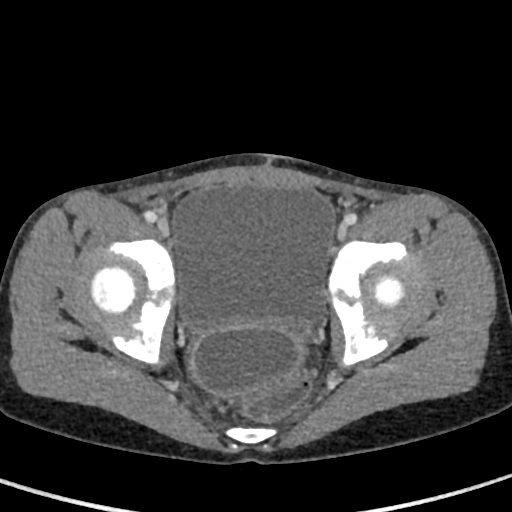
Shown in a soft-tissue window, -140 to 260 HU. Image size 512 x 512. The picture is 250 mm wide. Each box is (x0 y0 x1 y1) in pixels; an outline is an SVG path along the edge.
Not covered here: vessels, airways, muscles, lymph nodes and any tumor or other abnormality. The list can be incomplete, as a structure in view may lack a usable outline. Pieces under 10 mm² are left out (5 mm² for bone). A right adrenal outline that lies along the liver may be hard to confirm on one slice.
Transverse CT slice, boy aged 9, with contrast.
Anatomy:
- Head of the right femur: (90 267 134 313)
- Bladder: outline M234 184L309 188L331 202L335 219L324 279L326 313L318 325L297 328L267 322H239L196 326L182 318L172 225L174 210L193 192Z
- Large bowel: outline M236 325H266L294 330L304 347L299 370L280 383L242 395L220 397L204 389L190 370L191 352L206 332Z
- Rectum: outline M302 375L309 378L312 382L311 391L304 401L285 417L276 421L261 422L244 416L240 411V405L246 398Z
- Head of the left femur: (374 276 405 308)
- Remaining bones: outline M138 240H152L166 251L173 269V283L170 288H162L153 292L148 285V279L143 267L137 261L120 253H116L111 249L112 246L118 242H132Z; outline M164 300L169 302V310L163 325L156 361H144L119 349L114 342L116 337L118 336L125 340H131L141 334L135 325L140 319L142 307L147 302H152L158 305Z; (228 428 273 442); outline M351 242H372L378 244L398 242L405 249V254L400 259L378 261L367 268L358 277L359 295L357 297L349 296L341 289L334 293L330 289V276L338 254L343 247Z; outline M335 297L350 306L356 302L360 303L363 310L365 327L372 328L373 334L377 338L384 340L386 343L381 351L354 363L347 364L344 361L346 340L341 321L334 307L333 299Z
- Body surface (skin): outline M239 153L291 156L366 178L424 188L447 196L470 211L489 234L510 288V409L428 439L283 467L253 464L208 467L101 447L2 416L1 264L27 218L45 202L75 188Z